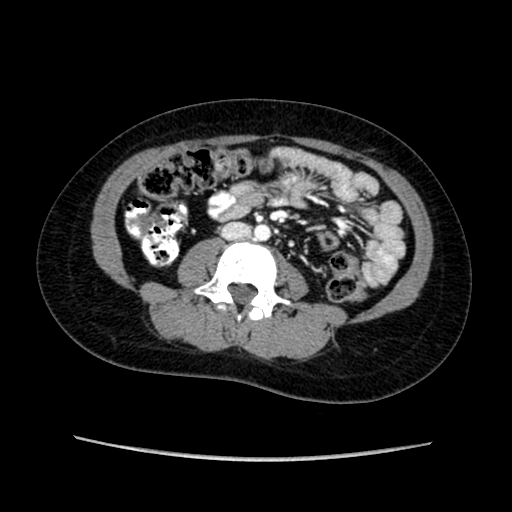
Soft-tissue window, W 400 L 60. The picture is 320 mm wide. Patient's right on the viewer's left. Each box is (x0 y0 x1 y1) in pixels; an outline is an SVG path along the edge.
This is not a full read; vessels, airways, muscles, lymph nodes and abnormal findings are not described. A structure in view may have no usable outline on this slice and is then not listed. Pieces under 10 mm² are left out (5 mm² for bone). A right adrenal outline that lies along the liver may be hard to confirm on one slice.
Axial CT image, girl, 10 years old, with intravenous and oral contrast.
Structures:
| Organ or tissue | Where |
|---|---|
| Small bowel | outline M277 146L324 156L341 162L353 173L363 170L373 176L379 183V189L375 195L364 190L358 196L357 201L364 207H378L385 201H394L400 206L399 226L405 233L406 251L386 284L372 288L362 275V261L367 258L366 243L375 236L374 229L356 209L336 197L327 176L310 169L304 168L303 171L319 186L303 193L307 208L260 204L248 214L227 222H219L207 214V200L216 191L226 190L245 179L258 184L276 179L280 175L279 161L267 153Z |
| Large bowel | outline M196 146L247 148L254 155L272 158L275 167L263 175L254 170L243 177L223 178L212 188H181L176 196L186 203L188 218L175 233L178 252L167 265L155 266L146 260L139 243L129 235L124 213L138 194L136 181L145 170L170 154Z; outline M322 230H329L333 232L340 240L339 245L330 252L324 250L318 242L316 234L317 232Z; outline M338 251L348 252L358 259L359 273L367 289V297L365 299L358 302H334L329 298L326 291V284L333 276L329 267V260L330 257Z |
| Bone | outline M241 242L264 247L274 260L276 276L273 291L278 297L289 303L276 302L268 317L263 316L254 320L249 316L254 307L251 301L258 292L252 283L230 282L227 290L232 298L231 303H215L206 295L195 291L213 278L224 251L232 244Z |
| Body surface (skin) | outline M233 98L293 100L359 116L404 142L442 186L467 243L471 297L467 318L456 344L447 357L416 384L379 401L334 405L293 399L234 381L136 371L109 363L86 351L50 313L38 284L36 252L46 216L71 178L102 147L139 122L182 106Z |